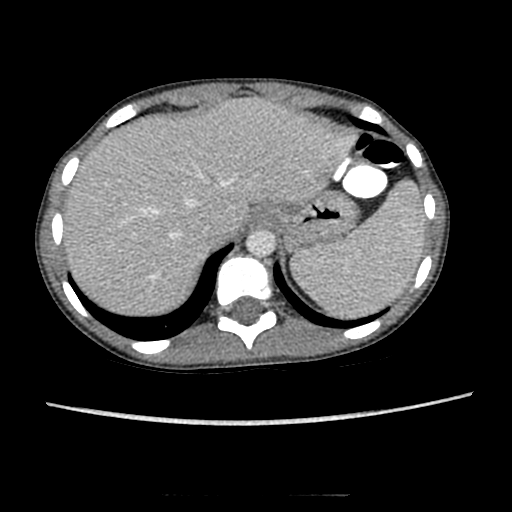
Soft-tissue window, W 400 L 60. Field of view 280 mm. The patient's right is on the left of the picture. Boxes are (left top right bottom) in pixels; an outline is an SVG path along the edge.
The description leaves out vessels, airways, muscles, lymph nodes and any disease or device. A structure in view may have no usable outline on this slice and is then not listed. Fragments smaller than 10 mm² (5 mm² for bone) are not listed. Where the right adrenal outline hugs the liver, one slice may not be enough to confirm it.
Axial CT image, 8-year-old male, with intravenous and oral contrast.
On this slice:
| Organ or tissue | Where |
|---|---|
| Spinal canal | (232 296 261 324) |
| Right lung | outline M224 249L227 252L217 265L213 289L207 302L197 316L174 335L162 339L128 337L97 319L81 299V297H84L97 308L124 318H160L167 316L181 308L189 300L200 281L208 259Z |
| Left lung | outline M276 268H278L281 273L285 285L311 310L333 320L354 323L348 327H334L330 325H321L319 323H315L307 317H305L288 300L277 284L274 278V271Z; (356 121 376 129) |
| Liver | outline M247 96L292 106L352 128L357 133L356 139L336 165L327 184L315 196L301 202L266 199L250 203L244 228L228 244L207 255L192 290L175 309L153 316H132L93 302L72 275L64 234L66 197L82 161L113 130L143 116L187 111Z |
| Spleen | outline M405 179L415 182L424 215L422 248L409 281L389 304L379 310L349 319L327 315L291 274L292 255L301 247L347 236L379 209L396 182Z |
| Stomach | outline M327 191L346 194L359 208L357 223L338 239L311 243L289 252L284 246L280 233L260 219L261 212L271 204L306 203Z |
| Large intestine | outline M365 132L398 146L404 152L405 160L395 167H382L380 169L384 173L386 180L382 192L368 197H360L348 192L342 179L336 180L334 174Z |
| Skeleton | (51 214 62 243); (62 158 78 184); (63 282 86 315); outline M128 105H131L132 109L135 112L134 115L114 126L109 127L106 125L112 115L118 110Z; (133 340 168 354); (217 257 270 305); outline M269 311H271L275 315V323L270 328L261 331L254 338L251 347L249 348L236 333L222 330L218 327V323L222 316L229 318L241 325L250 326L255 324L259 320L260 316Z; outline M374 321H377L379 325L371 333L360 338L346 337L345 333L348 330Z; (360 106 381 123); (406 144 421 166); (415 257 431 287); (423 194 434 218) |
| Outer skin contour | outline M204 78H280L346 90L378 105L423 147L447 198V248L441 271L430 293L394 331L357 351L318 361L176 373L140 367L110 353L79 330L60 310L42 278L35 250L38 211L56 163L106 111L124 98L154 86Z |